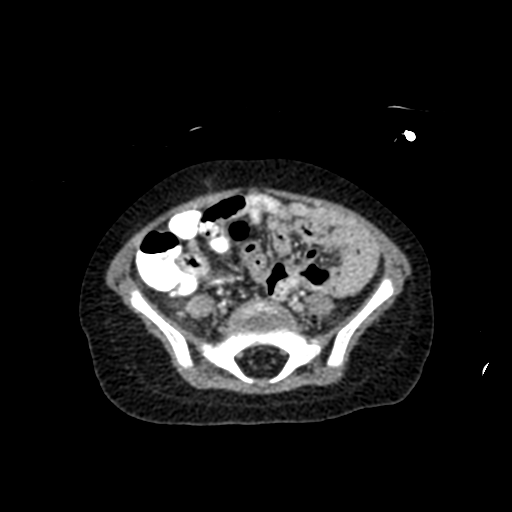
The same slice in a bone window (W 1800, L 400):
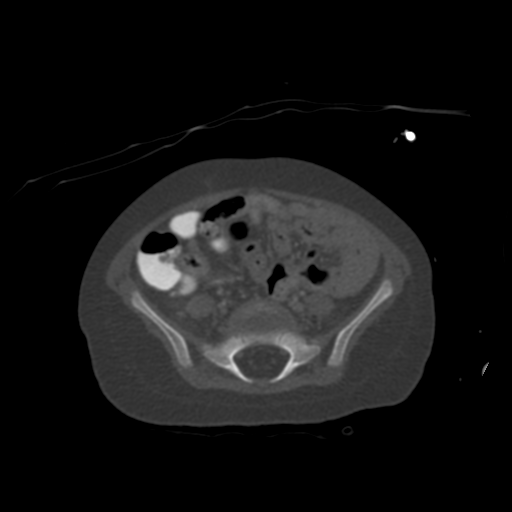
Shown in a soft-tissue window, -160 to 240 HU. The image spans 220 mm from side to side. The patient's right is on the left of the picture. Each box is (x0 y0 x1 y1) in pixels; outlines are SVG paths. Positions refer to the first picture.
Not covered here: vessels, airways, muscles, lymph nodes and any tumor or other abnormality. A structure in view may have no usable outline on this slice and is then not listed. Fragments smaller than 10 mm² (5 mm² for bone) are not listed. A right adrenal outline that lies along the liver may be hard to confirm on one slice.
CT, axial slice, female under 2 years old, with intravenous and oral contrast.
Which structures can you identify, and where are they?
| Label | Position |
|---|---|
| Small intestine | outline M194 238L198 242L211 264V269L209 272L201 277L183 268L176 260L185 249L188 241Z; outline M251 192L270 194L282 202L294 201L329 208L363 223L380 247L379 264L363 291L355 296L335 297L341 276L339 253L325 250L315 259L302 261L305 246L294 232L291 234V252L279 258L272 246L268 226L265 223L254 224L249 218L251 204L248 194Z |
| Large intestine | outline M242 191L248 201L245 218L268 259L272 263L287 260L295 264L320 262L335 266L339 274L331 296L296 287L285 301L272 299L251 279L234 248L218 256L200 234L189 238L175 258L184 271L197 278V287L189 295L162 293L142 280L136 267V252L147 232L184 210Z |
| Skeleton | outline M134 291H137L145 302L165 322L180 333L187 346L189 358L191 361L190 365L183 366L178 361L174 349L163 331L145 314L133 306L131 298L132 293Z; outline M281 330L292 332L301 337L309 345L316 344L319 346V350L308 361L297 366L285 377L274 382L270 381L281 372L290 355L284 349L272 343L255 341L241 349L233 357L240 371L251 382L242 380L204 355V345L215 348L233 335L249 333L266 334Z; outline M386 279L389 280L391 283L392 293L374 308L355 328L349 337L341 362L337 365H330L328 361L332 353L338 333L365 307L383 281Z |
| Outer skin contour | outline M260 158L293 159L332 171L376 198L415 235L429 265L434 314L431 346L417 382L404 397L393 403L316 422L170 425L145 421L124 412L105 394L96 377L80 321V291L92 254L115 220L137 198L170 174L205 161Z |